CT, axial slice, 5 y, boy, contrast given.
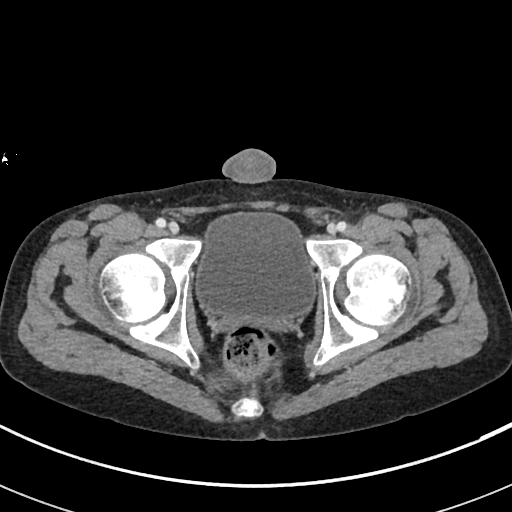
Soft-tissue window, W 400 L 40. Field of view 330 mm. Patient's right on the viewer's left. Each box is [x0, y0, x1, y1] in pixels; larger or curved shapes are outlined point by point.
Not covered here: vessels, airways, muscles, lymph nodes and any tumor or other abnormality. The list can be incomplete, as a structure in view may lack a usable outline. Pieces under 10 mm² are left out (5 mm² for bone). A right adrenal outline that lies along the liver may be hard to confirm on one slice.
Structures:
The right femoral head is at outline 132,254 143,255 151,259 161,270 164,279 163,304 154,314 138,321 127,321 115,315 108,307 100,288 100,276 107,264 120,256. The urinary bladder is at outline 241,212 278,214 299,229 315,286 313,302 305,312 285,319 233,317 216,313 199,300 195,283 205,248 206,229 221,216. Rectum at outline 242,325 254,326 263,330 273,339 278,347 277,356 272,363 257,380 250,384 243,383 233,377 226,369 222,358 227,335. Left femoral head: outline 370,255 384,255 399,261 406,268 410,278 410,295 403,311 394,321 385,324 371,324 358,319 348,310 344,302 350,293 346,284 347,273 357,261. Other bones at outline 165,238 196,240 201,245 187,270 190,275 185,297 186,332 189,344 199,360 197,369 192,369 173,352 144,342 130,333 131,327 144,326 161,315 167,314 175,301 177,291 171,268 164,261 146,251 149,244; [239, 399, 257, 416]; outline 309,240 348,240 361,247 362,250 358,255 339,268 333,285 333,302 343,316 377,332 374,339 341,351 321,364 314,362 313,353 320,347 324,334 322,271 308,252 306,243. Skin surface: outline 243,150 265,153 286,178 424,202 465,223 488,252 510,299 510,369 454,401 378,429 292,443 195,441 138,431 48,399 1,370 1,287 18,248 32,230 53,214 84,202 213,178 232,156.